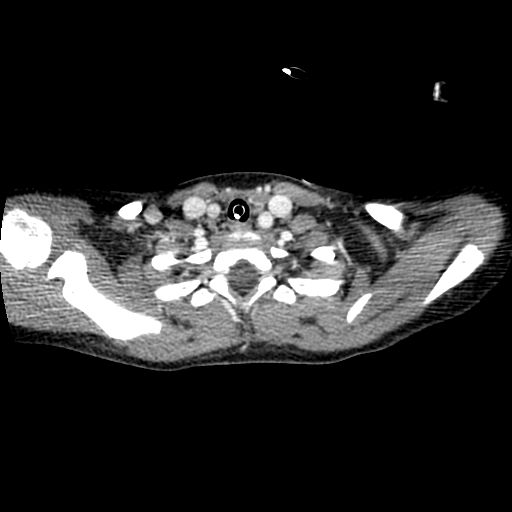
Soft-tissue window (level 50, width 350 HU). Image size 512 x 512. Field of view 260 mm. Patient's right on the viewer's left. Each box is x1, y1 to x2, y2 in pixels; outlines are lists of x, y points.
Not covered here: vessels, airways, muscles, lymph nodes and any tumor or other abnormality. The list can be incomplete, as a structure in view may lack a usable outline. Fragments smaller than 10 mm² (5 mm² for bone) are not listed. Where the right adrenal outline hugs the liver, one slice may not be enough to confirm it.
Transverse CT slice, 5 y, female, with intravenous contrast.
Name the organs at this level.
Spinal canal and esophagus.
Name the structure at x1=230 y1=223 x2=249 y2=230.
Esophagus.
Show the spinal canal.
Outline [237, 264, 247, 264, 256, 271, 257, 280, 255, 286, 248, 293, 239, 293, 235, 291, 230, 285, 229, 272].
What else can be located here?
- Bones: outline [15, 210, 23, 211, 30, 217, 41, 220, 48, 226, 51, 232, 50, 251, 45, 260, 35, 267, 29, 267, 26, 264, 22, 268, 16, 269, 1, 252, 3, 221, 9, 212]; outline [68, 250, 78, 252, 83, 256, 87, 280, 99, 294, 124, 310, 159, 322, 161, 324, 159, 332, 140, 333, 125, 340, 114, 338, 86, 313, 73, 306, 62, 293, 65, 279, 61, 276, 48, 277, 48, 271, 53, 263]; x1=119 y1=202 x2=141 y2=219; x1=151 y1=251 x2=177 y2=270; outline [194, 280, 197, 280, 199, 282, 197, 286, 186, 295, 179, 295, 171, 300, 163, 300, 160, 299, 156, 294, 156, 292, 164, 286]; x1=188 y1=249 x2=211 y2=263; x1=191 y1=288 x2=214 y2=306; outline [252, 248, 263, 252, 271, 264, 269, 269, 263, 271, 257, 268, 253, 263, 242, 257, 230, 265, 227, 271, 223, 274, 223, 276, 227, 284, 227, 292, 232, 298, 232, 300, 217, 292, 209, 285, 210, 281, 215, 276, 221, 273, 213, 267, 215, 259, 220, 252]; x1=251 y1=275 x2=275 y2=302; x1=270 y1=247 x2=286 y2=257; outline [298, 278, 328, 279, 340, 282, 337, 285, 336, 291, 329, 296, 313, 296, 309, 295, 306, 292, 299, 293, 294, 290, 293, 293, 295, 296, 295, 300, 292, 303, 279, 301, 273, 296, 275, 291, 282, 285, 292, 290, 293, 288, 289, 280]; x1=312 y1=246 x2=335 y2=264; x1=347 y1=293 x2=370 y2=321; outline [370, 204, 380, 204, 385, 206, 392, 206, 395, 208, 400, 213, 397, 228, 390, 228, 376, 220, 366, 208]; outline [469, 244, 474, 245, 481, 252, 483, 256, 481, 262, 463, 279, 428, 301, 426, 299, 427, 297, 444, 272, 463, 249]
- Skin surface: outline [225, 172, 283, 174, 341, 190, 376, 195, 412, 194, 469, 184, 483, 186, 492, 190, 510, 210, 510, 273, 483, 299, 460, 315, 383, 349, 333, 363, 239, 363, 158, 371, 59, 347, 27, 343, 15, 335, 1, 304, 4, 300, 0, 282, 1, 208, 13, 193, 23, 188, 152, 190]